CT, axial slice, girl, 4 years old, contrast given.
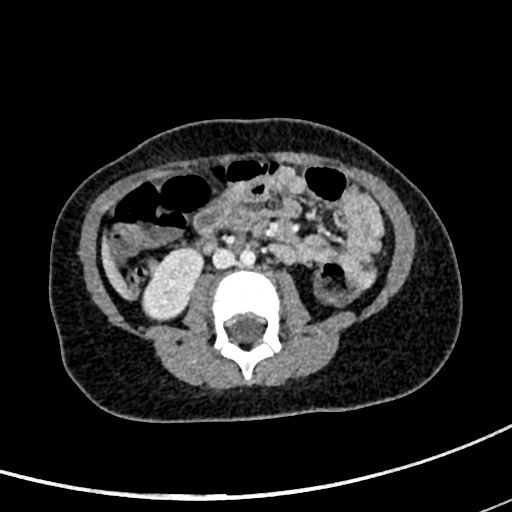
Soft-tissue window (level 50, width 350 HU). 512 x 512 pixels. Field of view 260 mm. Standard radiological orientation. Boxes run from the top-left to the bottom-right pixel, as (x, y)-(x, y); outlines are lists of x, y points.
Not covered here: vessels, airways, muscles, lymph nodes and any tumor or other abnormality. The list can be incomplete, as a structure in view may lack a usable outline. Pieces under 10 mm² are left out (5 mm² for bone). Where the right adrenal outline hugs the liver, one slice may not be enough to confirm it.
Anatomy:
[{"structure": "liver", "location": ["outline (104, 230) (106, 230) (107, 246) (110, 256) (125, 285) (133, 295) (134, 298) (131, 300) (124, 298) (113, 287) (105, 272) (101, 258) (101, 248)"]},
{"structure": "duodenum", "location": ["(268, 244)-(295, 264)"]},
{"structure": "small intestine", "location": ["outline (283, 164) (299, 177) (308, 166) (336, 167) (365, 189) (376, 202) (383, 219) (383, 240) (379, 252) (374, 255) (375, 280) (364, 292) (336, 261) (299, 262) (295, 249) (277, 240) (279, 226) (270, 219) (260, 220) (242, 232) (228, 228) (218, 230) (215, 235) (218, 245) (208, 255) (202, 254) (195, 246) (200, 235) (194, 229) (194, 220) (200, 211) (229, 184) (271, 176) with a hole (272, 189) (282, 196) (281, 209) (251, 210) (247, 207) (250, 202) (265, 201) with a hole (288, 191) (305, 192) (343, 210) (348, 232) (343, 252) (334, 252) (329, 240) (320, 234) (302, 239) (292, 232) (291, 219) (300, 215) (300, 206) (285, 197)"]},
{"structure": "large intestine", "location": ["outline (188, 173) (199, 174) (207, 180) (211, 191) (209, 202) (195, 212) (180, 238) (161, 247) (142, 250) (120, 270) (109, 246) (109, 212) (113, 204) (126, 192) (147, 181) (159, 186) (166, 178)", "outline (149, 257) (155, 258) (158, 261) (158, 263) (154, 268) (152, 276) (143, 288) (139, 298) (136, 299) (135, 295) (126, 282) (126, 275) (131, 268) (144, 267) (146, 265) (146, 259)", "(210, 159)-(279, 183)", "(312, 262)-(358, 307)"]},
{"structure": "right kidney", "location": ["outline (184, 247) (192, 248) (202, 256) (203, 266) (201, 271) (184, 308) (178, 314) (167, 319) (155, 319) (147, 315) (143, 308) (142, 299) (146, 287) (164, 258) (169, 253)"]},
{"structure": "bones", "location": ["outline (244, 271) (262, 275) (274, 288) (278, 300) (277, 339) (280, 344) (278, 351) (259, 360) (253, 366) (248, 379) (239, 364) (223, 355) (221, 349) (215, 346) (218, 336) (213, 311) (215, 296) (223, 280) with a hole (245, 311) (252, 311) (268, 321) (263, 337) (265, 342) (249, 352) (244, 352) (229, 343) (222, 327) (224, 320) (237, 312)"]},
{"structure": "skin surface", "location": ["outline (263, 117) (299, 118) (341, 130) (379, 153) (428, 199) (451, 240) (461, 278) (461, 324) (449, 357) (438, 372) (413, 393) (351, 411) (226, 423) (136, 422) (104, 411) (85, 396) (66, 371) (50, 309) (50, 246) (64, 204) (93, 172) (164, 130) (206, 119)"]}]